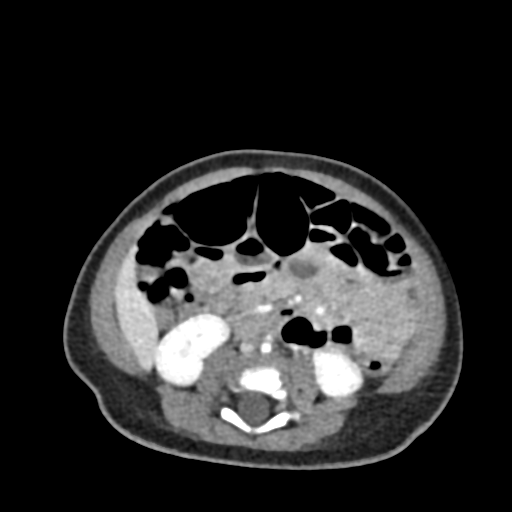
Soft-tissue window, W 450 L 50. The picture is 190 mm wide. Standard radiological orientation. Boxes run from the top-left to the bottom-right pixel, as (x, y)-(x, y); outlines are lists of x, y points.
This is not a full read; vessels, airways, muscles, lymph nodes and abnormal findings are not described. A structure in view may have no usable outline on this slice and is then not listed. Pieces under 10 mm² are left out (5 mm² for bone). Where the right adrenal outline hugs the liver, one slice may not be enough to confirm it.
Pediatric CT, axial slice, female, younger than 2 years, with contrast.
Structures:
Liver at outline (129, 253) (133, 255) (133, 283) (151, 308) (157, 327) (157, 340) (153, 349) (151, 366) (146, 370) (140, 366) (128, 344) (116, 309) (115, 290) (118, 273). Large intestine at outline (267, 170) (283, 171) (291, 177) (309, 217) (307, 242) (293, 254) (282, 257) (253, 233) (221, 246) (194, 241) (191, 249) (181, 254) (181, 259) (193, 288) (207, 303) (208, 309) (188, 315) (161, 334) (149, 301) (134, 281) (134, 241) (138, 233) (163, 207) (190, 192); (356, 354)-(389, 381). The right kidney is at outline (202, 313) (212, 313) (223, 318) (230, 328) (228, 338) (202, 360) (203, 368) (195, 382) (190, 385) (175, 385) (165, 381) (158, 373) (154, 361) (158, 343) (177, 324). The small intestine is at outline (292, 174) (309, 178) (364, 205) (405, 239) (419, 275) (422, 317) (415, 344) (398, 366) (390, 367) (375, 353) (365, 353) (356, 358) (334, 348) (293, 353) (278, 337) (276, 309) (250, 313) (229, 321) (210, 311) (208, 302) (196, 290) (183, 259) (183, 254) (191, 251) (194, 245) (223, 247) (253, 234) (272, 253) (286, 258) (307, 244) (310, 214). The duodenum is at outline (272, 310) (276, 311) (277, 313) (276, 333) (267, 334) (252, 340) (235, 340) (233, 338) (233, 324) (237, 320) (249, 315). Left kidney: outline (321, 349) (341, 352) (355, 363) (363, 378) (358, 389) (352, 393) (339, 397) (330, 397) (320, 389) (314, 371) (314, 352). Bones at (221, 408)-(251, 431); outline (257, 368) (273, 368) (279, 373) (278, 378) (281, 382) (280, 388) (285, 391) (285, 396) (282, 399) (274, 397) (270, 393) (264, 391) (249, 389) (241, 384) (240, 379) (243, 373) (246, 370) (255, 370); (255, 412)-(291, 432). Skin surface at outline (231, 150) (311, 154) (358, 168) (390, 188) (415, 213) (437, 243) (453, 278) (461, 310) (461, 369) (453, 392) (437, 418) (398, 453) (374, 463) (342, 469) (260, 469) (170, 455) (123, 435) (104, 416) (70, 366) (64, 349) (66, 308) (78, 273) (96, 241) (122, 210) (153, 182) (193, 160).